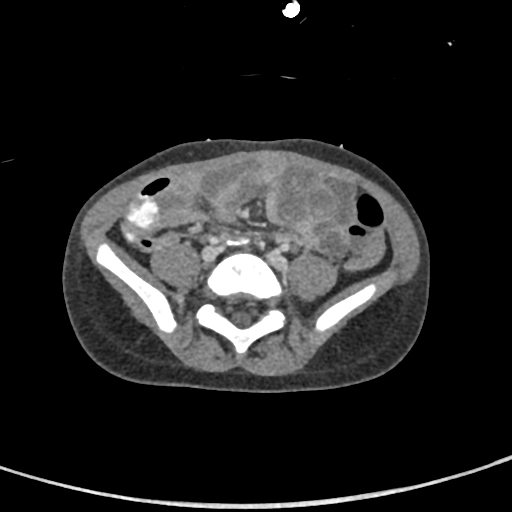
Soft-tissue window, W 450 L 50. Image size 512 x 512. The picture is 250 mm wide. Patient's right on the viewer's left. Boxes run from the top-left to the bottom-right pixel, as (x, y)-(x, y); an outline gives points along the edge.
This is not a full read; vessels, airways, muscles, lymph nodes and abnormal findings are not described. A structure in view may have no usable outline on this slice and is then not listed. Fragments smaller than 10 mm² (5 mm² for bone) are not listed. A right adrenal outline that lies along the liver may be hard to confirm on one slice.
Axial CT, 3-year-old male, with contrast.
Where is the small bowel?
Outline (259, 156) (288, 160) (355, 184) (354, 217) (368, 232) (365, 247) (358, 253) (341, 258) (323, 255) (312, 249) (296, 231) (272, 224) (266, 217) (265, 201) (261, 196) (242, 204) (232, 224) (197, 220) (159, 229) (157, 200) (173, 184) (172, 175); (226, 236)-(250, 245).
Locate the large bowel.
Outline (160, 175) (168, 176) (171, 179) (171, 183) (155, 200) (159, 215) (157, 230) (159, 232) (174, 231) (179, 235) (179, 241) (154, 247) (148, 253) (144, 253) (136, 250) (128, 243) (120, 229) (120, 221) (126, 206) (140, 186); outline (363, 189) (371, 192) (379, 200) (385, 212) (385, 254) (383, 258) (372, 267) (365, 269) (346, 269) (343, 266) (344, 262) (349, 257) (361, 254) (367, 247) (370, 239) (370, 232) (357, 220) (355, 215) (356, 198).
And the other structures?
- Bone: outline (102, 245) (106, 245) (126, 267) (163, 295) (175, 322) (174, 327) (170, 331) (161, 329) (142, 298) (120, 277) (98, 261) (97, 254); outline (206, 304) (211, 305) (220, 316) (231, 324) (244, 330) (256, 324) (273, 310) (276, 310) (282, 314) (283, 323) (279, 328) (255, 339) (240, 352) (228, 338) (203, 325) (198, 320) (198, 311); (208, 254)-(280, 297); outline (370, 285) (374, 287) (374, 291) (368, 299) (349, 311) (329, 327) (323, 330) (318, 329) (317, 321) (325, 311) (335, 304)
- Body surface (skin): outline (218, 138) (240, 141) (305, 138) (327, 142) (362, 156) (401, 189) (417, 213) (427, 239) (429, 293) (417, 337) (396, 365) (372, 379) (344, 387) (250, 393) (137, 383) (103, 369) (86, 353) (70, 322) (62, 287) (66, 244) (81, 208) (105, 184) (143, 160) (179, 144)